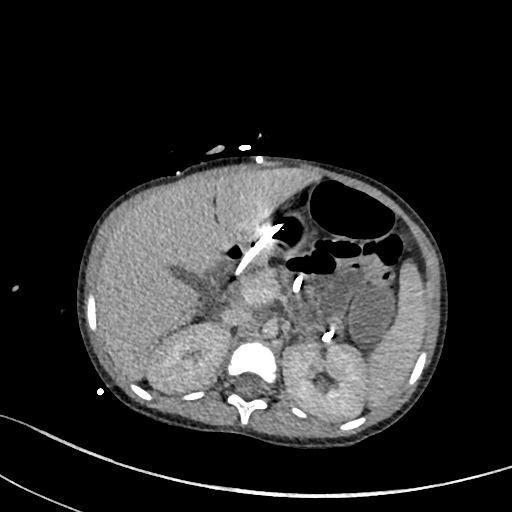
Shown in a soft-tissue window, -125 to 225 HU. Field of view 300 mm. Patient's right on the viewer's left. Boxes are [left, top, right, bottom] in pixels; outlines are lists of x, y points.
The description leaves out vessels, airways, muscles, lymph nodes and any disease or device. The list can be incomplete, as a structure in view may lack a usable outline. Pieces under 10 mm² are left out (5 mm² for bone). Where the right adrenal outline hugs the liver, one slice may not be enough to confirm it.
Transverse CT slice, 3 y, boy, contrast given.
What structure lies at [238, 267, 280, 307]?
Pancreas.
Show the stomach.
At [250, 211, 309, 258]; 6.9 cm².
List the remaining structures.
Liver: outline 268,168 301,168 318,172 322,177 239,235 205,273 181,263 170,263 165,267 164,273 169,279 195,291 195,315 152,348 143,368 145,377 138,382 130,381 108,353 97,321 97,278 110,232 130,208 155,194 209,178; 69.9 cm²
Right kidney: outline 203,323 217,323 225,327 230,334 229,347 213,377 205,385 188,392 167,393 155,387 149,381 146,372 154,350 175,332; 14.9 cm²
Gallbladder: [166, 265, 201, 286]; 1.7 cm²
Duodenum: outline 240,238 243,238 246,241 261,260 259,263 249,268 238,279 231,294 226,299 217,299 214,295 211,280 212,267 217,259; 5.8 cm²
Spinal canal: [234, 371, 263, 399]
Small intestine: outline 393,232 400,233 405,243 404,253 394,270 394,282 366,282 355,290 349,299 344,339 326,343 303,336 284,304 278,262 315,237 374,241; 29.6 cm²
Left kidney: outline 301,342 319,344 324,360 327,349 335,344 349,344 359,351 367,368 367,386 363,409 356,417 330,424 304,411 290,397 283,379 283,351; 19.5 cm²
Large intestine: outline 325,178 334,178 362,190 394,210 397,220 393,230 377,239 343,238 324,232 296,206 295,199 303,190; [349, 284, 395, 349]; 23.1 cm²
Spleen: outline 405,263 415,266 423,286 424,333 415,362 401,385 382,404 371,408 368,402 368,361 396,319 400,270; 15.5 cm²
Bones: [88, 299, 95, 327]; [133, 386, 149, 399]; [186, 392, 201, 399]; outline 232,395 236,395 246,402 250,402 253,400 261,400 265,405 264,407 253,409 250,412 247,420 244,422 242,421 238,408 228,400; [229, 343, 275, 381]; [293, 408, 303, 416]; [343, 419, 363, 429]; [410, 355, 425, 382]
Skin surface: outline 256,153 321,162 377,181 419,216 433,236 443,260 447,283 447,323 435,370 418,399 400,418 353,445 327,449 281,447 234,433 184,429 141,415 124,405 103,385 80,333 74,307 78,271 90,232 103,212 125,192 148,180 172,174 196,162 226,156 236,160